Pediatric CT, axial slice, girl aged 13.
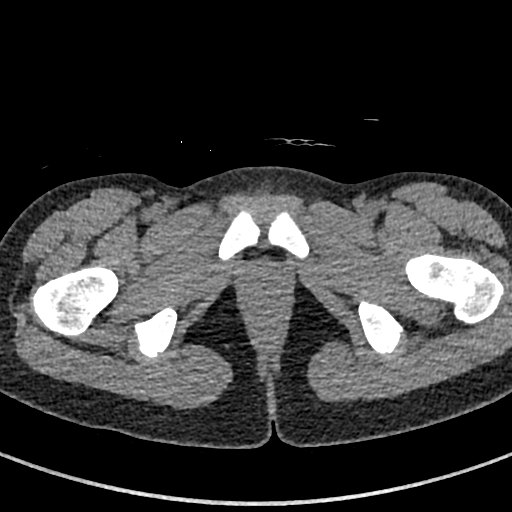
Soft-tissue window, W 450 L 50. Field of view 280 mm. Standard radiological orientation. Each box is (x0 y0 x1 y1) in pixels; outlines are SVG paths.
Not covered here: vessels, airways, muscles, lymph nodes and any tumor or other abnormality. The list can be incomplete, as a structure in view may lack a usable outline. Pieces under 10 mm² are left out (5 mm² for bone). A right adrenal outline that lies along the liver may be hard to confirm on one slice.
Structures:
Right proximal femur: outline M88 267L106 268L115 274L117 291L114 297L83 331L65 334L51 329L34 309L32 302L34 292L53 278Z
Left proximal femur: outline M423 254L470 259L487 268L503 288L493 311L479 321L467 323L455 315L453 302L417 289L406 275L405 264Z
Other bones: (135 307 176 357); outline M242 211L247 212L250 215L253 222L259 229L257 241L254 244L246 245L227 259H222L218 253L220 244L232 222Z; outline M283 212H286L289 215L305 239L309 249L304 257H299L285 247L278 244H273L269 240L268 234L272 222L278 215Z; (358 301 402 353)
Outer skin contour: outline M252 166L297 168L341 182H360L398 172L448 174L476 182L510 202V396L441 423L367 441L299 447L272 440L250 449H213L146 441L86 427L1 395L0 239L25 208L49 190L83 178L137 173L169 184L184 185L228 170Z